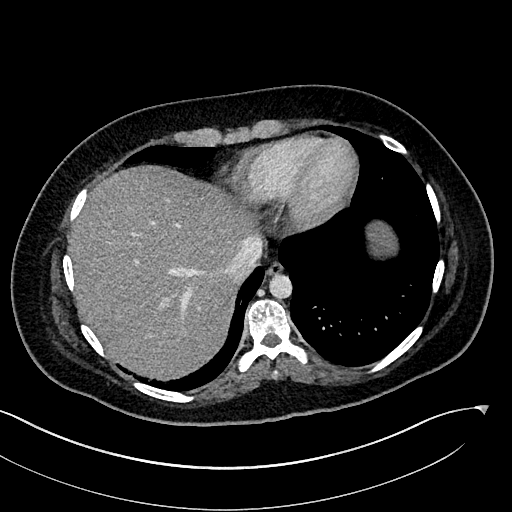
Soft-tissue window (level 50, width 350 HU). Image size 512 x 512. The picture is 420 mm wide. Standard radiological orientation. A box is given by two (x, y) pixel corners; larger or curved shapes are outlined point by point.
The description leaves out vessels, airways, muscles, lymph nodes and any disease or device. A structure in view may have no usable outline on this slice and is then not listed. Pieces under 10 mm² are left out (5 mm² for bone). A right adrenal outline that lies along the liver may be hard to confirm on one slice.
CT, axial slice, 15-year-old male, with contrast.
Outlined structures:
Spinal canal at (263, 333)-(279, 347). The right lung is at (127, 145)-(216, 171); outline (256, 269) (259, 271) (259, 286) (245, 309) (241, 337) (237, 348) (225, 368) (211, 381) (193, 389) (174, 391) (155, 385) (153, 382) (164, 383) (186, 376) (207, 363) (219, 351) (228, 335) (238, 291) (244, 281). Left lung at outline (338, 126) (378, 140) (407, 161) (425, 188) (439, 244) (429, 302) (423, 316) (390, 351) (362, 365) (331, 361) (304, 338) (292, 318) (290, 303) (294, 284) (290, 271) (278, 258) (286, 239) (323, 226) (352, 203) (360, 176) (361, 154) (348, 139) (329, 129) with a hole (376, 216) (390, 221) (402, 239) (400, 257) (380, 266) (367, 264) (359, 252) (361, 225). Heart: outline (311, 130) (330, 132) (348, 142) (358, 159) (357, 180) (351, 198) (341, 209) (318, 225) (289, 234) (284, 229) (286, 204) (280, 200) (261, 205) (243, 201) (231, 186) (232, 166) (237, 154) (248, 146). Esophagus: (267, 261)-(282, 275). Liver: outline (141, 164) (186, 174) (226, 191) (244, 204) (258, 223) (257, 229) (244, 238) (224, 269) (225, 277) (238, 287) (238, 291) (223, 343) (204, 364) (170, 380) (138, 374) (106, 354) (90, 327) (80, 321) (75, 272) (69, 252) (72, 226) (90, 193) (107, 177); (365, 220)-(398, 259). Bones: (63, 256)-(73, 289); outline (83, 190) (85, 190) (86, 195) (85, 201) (77, 215) (71, 218) (70, 214) (72, 206) (77, 196); outline (83, 325) (87, 326) (97, 338) (102, 347) (102, 355) (98, 353) (86, 339) (81, 329); outline (136, 383) (145, 384) (160, 390) (177, 392) (184, 396) (190, 397) (191, 399) (182, 402) (154, 397) (139, 390) (135, 386); outline (260, 300) (274, 301) (282, 307) (287, 320) (286, 323) (289, 326) (288, 340) (291, 344) (303, 350) (306, 359) (304, 363) (286, 351) (281, 351) (272, 359) (262, 353) (257, 356) (244, 371) (240, 370) (240, 360) (254, 347) (254, 339) (250, 333) (247, 314) (252, 305) with a hole (272, 332) (275, 332) (282, 341) (273, 348) (262, 345) (260, 341) (264, 335); outline (417, 328) (421, 328) (420, 334) (416, 340) (403, 353) (388, 364) (373, 371) (373, 369) (379, 363); outline (381, 136) (386, 136) (395, 140) (404, 148) (405, 151) (397, 151) (389, 148) (385, 144) (385, 141); outline (428, 185) (433, 191) (437, 201) (439, 209) (439, 220) (436, 218) (430, 198) (428, 196); (433, 261)-(443, 291). Skin surface at outline (297, 84) (352, 88) (394, 104) (418, 120) (438, 140) (469, 181) (491, 232) (493, 278) (483, 319) (467, 348) (436, 371) (364, 403) (247, 425) (190, 427) (146, 421) (70, 391) (46, 376) (31, 358) (18, 331) (12, 308) (10, 276) (14, 252) (26, 218) (59, 163) (101, 127) (143, 108).